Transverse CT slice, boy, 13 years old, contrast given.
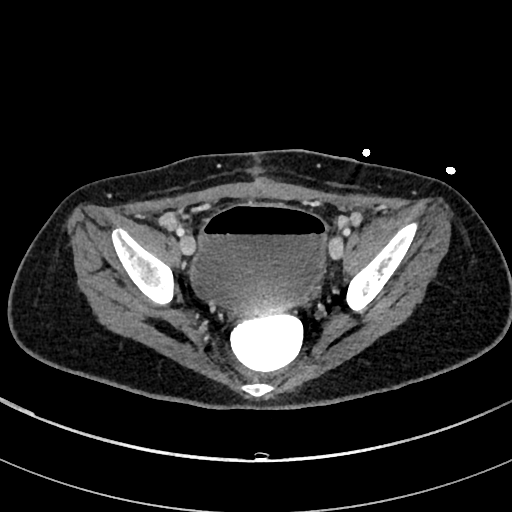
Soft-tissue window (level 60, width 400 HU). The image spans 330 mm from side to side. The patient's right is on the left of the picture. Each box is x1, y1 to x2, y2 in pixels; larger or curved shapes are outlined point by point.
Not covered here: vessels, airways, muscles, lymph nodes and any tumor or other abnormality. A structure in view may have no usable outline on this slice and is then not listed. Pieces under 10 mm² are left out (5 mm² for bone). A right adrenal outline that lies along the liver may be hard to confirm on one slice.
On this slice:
Bladder: outline [238, 203, 283, 204, 313, 212, 324, 220, 327, 233, 323, 270, 311, 292, 297, 304, 270, 313, 245, 312, 210, 303, 195, 293, 190, 271, 198, 250, 200, 230, 214, 214]
Rectum: outline [278, 313, 289, 314, 300, 321, 302, 339, 298, 352, 290, 361, 272, 370, 261, 371, 247, 366, 239, 360, 232, 349, 230, 342, 232, 330, 239, 323, 250, 318]
Bone: outline [117, 229, 125, 231, 140, 246, 171, 270, 173, 295, 168, 302, 164, 304, 155, 302, 129, 276, 116, 252, 112, 240, 112, 233]; outline [252, 384, 266, 384, 271, 386, 272, 389, 261, 395, 256, 396, 242, 388, 243, 386]; outline [412, 223, 416, 225, 415, 232, 397, 267, 382, 288, 365, 306, 360, 310, 352, 309, 346, 300, 348, 287, 352, 279, 402, 228]
Body surface (skin): outline [285, 149, 347, 157, 370, 165, 408, 170, 448, 183, 476, 211, 510, 265, 510, 331, 476, 359, 436, 377, 334, 405, 279, 411, 203, 409, 151, 399, 56, 369, 34, 358, 18, 344, 7, 316, 12, 281, 40, 229, 71, 193, 97, 180, 157, 168, 192, 156]